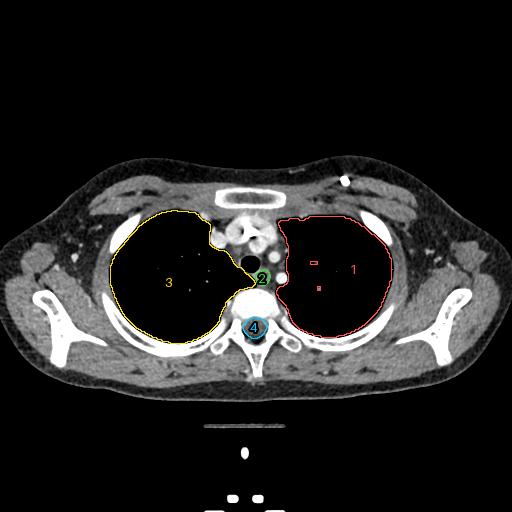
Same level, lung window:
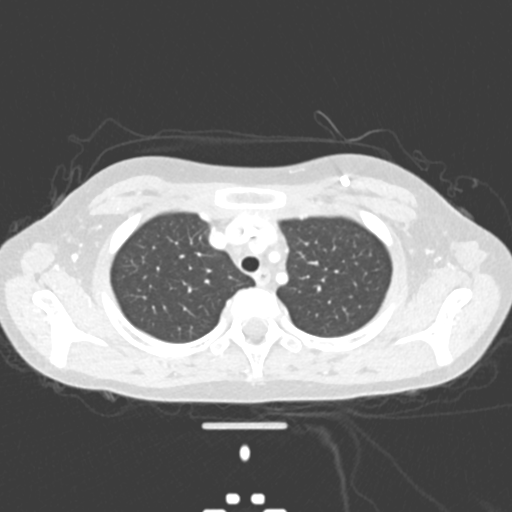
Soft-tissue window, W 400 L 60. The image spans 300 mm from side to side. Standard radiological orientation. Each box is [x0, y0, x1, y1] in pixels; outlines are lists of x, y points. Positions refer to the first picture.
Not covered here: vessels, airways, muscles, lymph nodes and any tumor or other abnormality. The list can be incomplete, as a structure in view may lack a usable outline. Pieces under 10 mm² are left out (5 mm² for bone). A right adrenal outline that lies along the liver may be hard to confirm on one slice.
CT, axial slice, female, 10 years old, contrast given.
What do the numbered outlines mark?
1: left lung
2: esophagus
3: right lung
4: spinal canal
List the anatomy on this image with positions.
| Structure | Location |
|---|---|
| Spinal canal | [243, 317, 266, 338] |
| Right lung | outline 171,210 195,212 208,222 209,243 226,251 255,282 252,287 237,291 225,303 219,321 209,332 185,343 162,341 136,328 122,313 110,285 110,265 118,249 143,222; 44.0 cm² |
| Left lung | outline 309,216 344,216 358,222 385,245 391,258 391,280 381,306 364,325 344,335 321,337 299,329 276,294 277,288 288,280 288,246 278,222 289,218 303,220; 37.9 cm² |
| Esophagus | [255, 269, 270, 285] |
| Bones | outline 41,290 50,291 58,299 77,329 99,338 106,344 101,345 87,340 72,341 68,347 65,364 59,367 53,363 50,359 52,343 49,318 47,313 32,300 32,296 37,291; outline 251,289 271,294 279,312 274,316 265,317 242,318 237,315 241,321 244,341 253,346 264,343 268,320 271,318 281,330 300,344 297,351 292,351 281,343 283,337 279,336 270,345 263,359 261,375 255,377 244,350 231,337 227,339 227,346 217,354 209,345 184,356 164,357 147,352 120,334 110,321 102,301 104,293 126,321 142,334 167,344 187,344 210,333 223,320 225,325 216,339 222,337 234,320 235,316 231,310 235,298 241,292; outline 138,214 138,222 132,231 114,251 110,251 110,242 116,230 128,219; [215, 188, 285, 208]; outline 391,305 393,305 393,310 385,325 372,338 349,350 324,351 316,347 308,346 287,329 282,321 282,318 285,317 286,320 296,329 318,338 342,338 358,332 371,324; outline 361,212 367,212 375,216 384,224 391,238 391,242 389,244 385,242 364,223 361,216; outline 460,288 468,289 472,293 472,296 456,312 452,319 453,323 447,345 451,356 451,360 449,362 440,365 437,362 433,348 422,339 397,343 397,341 401,338 416,334 431,326 435,322 446,298 454,290 |
| Skin surface | outline 345,154 382,160 412,174 453,209 510,250 510,312 483,352 454,377 416,389 341,399 162,401 80,387 55,379 37,369 1,330 1,244 49,214 103,170 136,158 171,158 230,169 280,169 |